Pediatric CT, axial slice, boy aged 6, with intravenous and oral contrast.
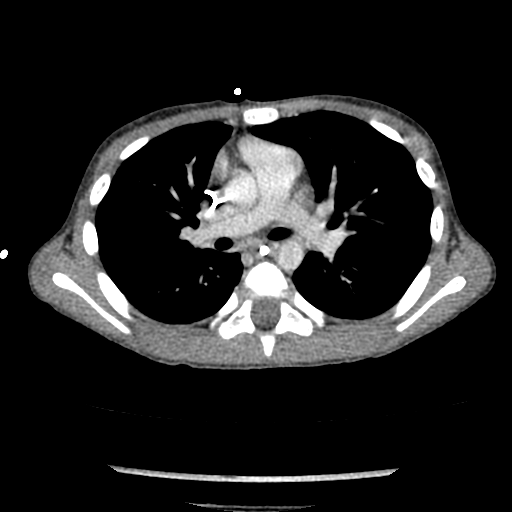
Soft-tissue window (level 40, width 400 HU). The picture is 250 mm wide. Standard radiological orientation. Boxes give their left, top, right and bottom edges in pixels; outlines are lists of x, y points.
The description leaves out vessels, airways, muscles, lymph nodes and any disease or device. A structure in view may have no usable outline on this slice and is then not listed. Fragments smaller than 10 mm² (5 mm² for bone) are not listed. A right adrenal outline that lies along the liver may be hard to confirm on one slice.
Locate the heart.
Outline (244, 139) (284, 146) (303, 160) (310, 191) (303, 206) (287, 225) (229, 231) (218, 227) (210, 218) (204, 203) (208, 177) (220, 153) (231, 143).
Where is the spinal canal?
Outline (262, 297) (270, 297) (275, 299) (279, 303) (281, 312) (278, 321) (267, 330) (262, 330) (258, 328) (251, 319) (252, 305) (257, 299).
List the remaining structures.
- Right lung: outline (202, 122) (224, 124) (231, 128) (231, 132) (213, 159) (203, 189) (205, 195) (195, 213) (197, 225) (182, 226) (177, 238) (200, 250) (215, 250) (217, 241) (226, 238) (230, 245) (221, 251) (238, 254) (241, 274) (225, 302) (215, 312) (187, 323) (169, 323) (141, 311) (109, 275) (100, 256) (96, 213) (125, 160) (153, 139) (175, 128) with a hole (194, 155) (196, 185) (191, 191) (187, 186) (184, 164) with a hole (170, 185) (180, 196) (180, 202) (166, 189) with a hole (167, 209) (175, 211) (182, 219) (171, 218) (165, 212)
- Left lung: outline (320, 110) (360, 120) (400, 144) (413, 160) (415, 171) (431, 196) (430, 243) (423, 264) (392, 305) (369, 317) (339, 317) (318, 308) (298, 290) (293, 276) (309, 252) (318, 252) (330, 264) (334, 263) (336, 253) (345, 240) (358, 233) (348, 225) (351, 217) (367, 218) (380, 225) (385, 223) (359, 209) (366, 199) (362, 197) (339, 214) (341, 220) (336, 227) (330, 227) (329, 222) (336, 213) (336, 164) (331, 166) (325, 194) (318, 199) (299, 152) (290, 145) (260, 137) (252, 131) (255, 126) with a hole (342, 269) (352, 280) (351, 289) (339, 278)
- Esophagus: left=255, top=242, right=272, bottom=258
- Skeleton: outline (58, 272) (66, 275) (104, 311) (113, 316) (129, 331) (126, 333) (120, 330) (101, 315) (80, 295) (71, 290) (60, 287) (54, 283) (52, 277) (54, 274); left=83, top=222, right=97, bottom=253; left=90, top=175, right=109, bottom=203; outline (102, 273) (111, 280) (124, 297) (126, 302) (126, 312) (128, 315) (127, 317) (119, 313) (110, 304) (103, 294) (98, 281) (98, 275); left=120, top=137, right=147, bottom=158; outline (246, 300) (249, 300) (251, 303) (249, 316) (253, 324) (252, 331) (250, 333) (244, 331) (232, 337) (224, 338) (220, 334) (220, 326) (222, 323) (226, 322) (241, 307); left=220, top=293, right=237, bottom=314; outline (258, 108) (273, 108) (276, 110) (277, 116) (273, 120) (262, 123) (247, 122) (245, 120) (244, 113) (248, 110); outline (263, 262) (273, 264) (281, 272) (287, 284) (287, 287) (281, 290) (282, 294) (276, 296) (261, 295) (257, 293) (254, 294) (253, 290) (246, 284) (245, 279) (249, 272) (258, 264); left=261, top=336, right=274, bottom=355; outline (283, 303) (286, 303) (297, 311) (302, 317) (310, 321) (312, 327) (311, 332) (308, 335) (301, 335) (289, 330) (281, 333) (277, 331) (276, 326) (281, 317) (281, 305); left=293, top=293, right=322, bottom=325; left=371, top=120, right=404, bottom=142; outline (425, 267) (429, 268) (429, 277) (423, 291) (411, 307) (401, 315) (396, 315) (398, 306) (408, 288) (417, 275); outline (456, 276) (461, 276) (465, 280) (465, 283) (461, 289) (442, 296) (401, 331) (396, 328) (402, 322) (404, 322) (412, 316) (427, 301); left=416, top=159, right=436, bottom=186; left=430, top=207, right=443, bottom=241
- Outer skin contour: outline (306, 96) (351, 96) (378, 102) (405, 114) (427, 133) (443, 166) (459, 218) (493, 263) (493, 281) (480, 299) (438, 329) (378, 357) (315, 367) (202, 369) (161, 363) (139, 355) (62, 315) (33, 291) (28, 277) (33, 256) (64, 221) (94, 153) (117, 129) (156, 110) (181, 104) (236, 98) (280, 101)